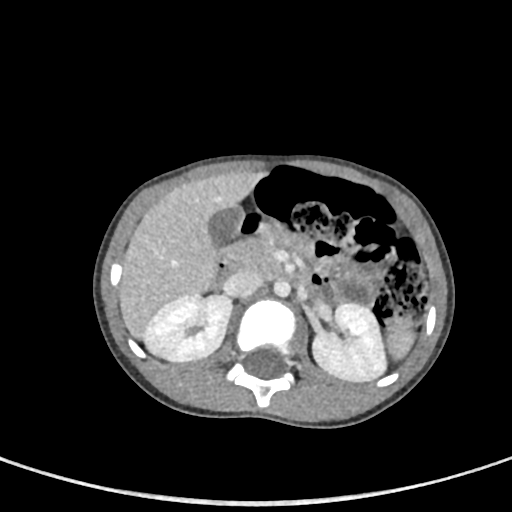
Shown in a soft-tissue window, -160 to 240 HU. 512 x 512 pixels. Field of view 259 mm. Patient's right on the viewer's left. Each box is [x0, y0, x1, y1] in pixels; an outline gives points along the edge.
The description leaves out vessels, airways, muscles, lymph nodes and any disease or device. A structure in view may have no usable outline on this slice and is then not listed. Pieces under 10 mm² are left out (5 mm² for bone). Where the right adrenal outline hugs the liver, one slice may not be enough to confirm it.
CT, axial slice, 5 y, girl, with contrast.
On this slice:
The vertebral canal is at outline 258,348 271,348 277,351 283,357 284,366 282,371 277,376 272,378 262,378 253,374 248,369 246,365 246,359 252,351. The liver is at outline 248,171 263,173 239,200 217,207 205,220 205,234 217,247 209,289 165,299 143,322 141,339 132,336 122,316 120,282 129,242 144,215 165,195 186,182. Gallbladder: outline 232,205 240,206 243,210 243,216 239,224 226,242 221,244 214,243 207,233 208,218 216,210. The spleen is at outline 391,327 405,328 413,332 415,335 415,341 411,351 407,356 398,362 395,362 390,357 384,335 386,330. The pancreas is at outline 256,241 263,241 271,246 273,255 282,269 281,274 276,279 265,279 256,272 244,266 243,258 245,251 249,245. The duodenum is at outline 250,210 256,211 263,216 262,226 244,249 240,265 225,280 223,290 212,291 212,279 218,251 233,236 245,215; [290, 271, 309, 286]. Small bowel: outline 360,218 379,220 395,227 398,233 393,248 395,258 366,306 345,302 332,307 321,299 310,297 311,273 308,264 295,252 258,238 267,219 298,237 341,244. Large bowel: outline 282,163 375,188 390,202 397,220 389,224 372,217 360,217 348,236 338,243 293,233 255,209 249,200 250,192 259,180; outline 400,237 410,238 417,244 427,272 428,310 419,332 401,325 382,328 370,308 382,278 396,259 395,244. Right kidney at outline 217,293 230,299 232,309 224,338 213,353 193,361 170,362 156,356 146,347 143,340 144,324 163,303 185,294 199,294 205,298. Left kidney at outline 349,303 367,308 377,320 381,332 387,367 381,376 370,381 355,382 336,377 318,365 312,352 312,342 322,331 334,332 343,340 346,338 334,318 334,311 338,306. Bone: [111, 265, 121, 283]; [130, 342, 143, 356]; outline 236,365 240,365 246,373 262,380 272,380 280,378 286,374 289,374 292,379 288,388 276,391 272,394 269,399 269,402 265,406 260,406 254,393 249,388 237,384 228,377 229,372; outline 263,300 280,303 286,307 293,316 293,331 286,343 285,350 272,343 264,343 244,350 238,343 240,325 246,311 255,303; [379, 374, 396, 385]; [426, 309, 435, 332]. The body surface (skin) is at outline 233,154 318,155 346,160 393,178 406,187 431,216 451,265 454,285 451,326 439,355 426,374 401,399 376,415 335,428 300,427 251,417 192,415 173,409 146,393 110,351 96,315 93,276 102,239 115,213 136,188 155,176 206,158.